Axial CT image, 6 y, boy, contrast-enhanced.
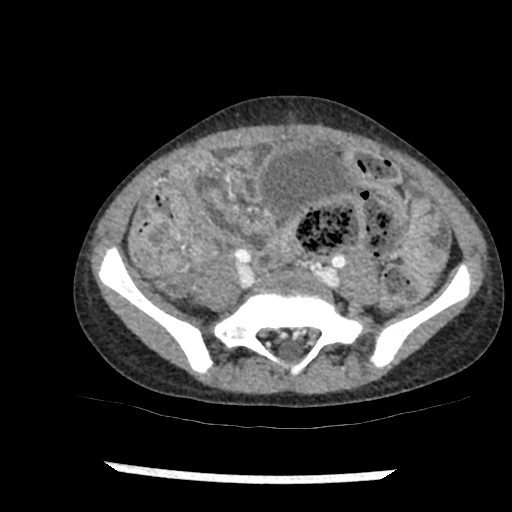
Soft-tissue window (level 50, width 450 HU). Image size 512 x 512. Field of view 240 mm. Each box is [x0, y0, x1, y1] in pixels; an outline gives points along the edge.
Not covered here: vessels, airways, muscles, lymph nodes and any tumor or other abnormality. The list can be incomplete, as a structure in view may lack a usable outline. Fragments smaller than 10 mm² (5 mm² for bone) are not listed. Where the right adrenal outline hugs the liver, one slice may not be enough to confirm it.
Outlined structures:
The small intestine is at outline 240,139 277,139 281,143 256,172 259,195 278,225 274,269 258,276 253,269 250,251 244,247 232,247 215,256 202,269 192,292 188,291 182,271 164,277 145,277 130,257 127,237 138,202 148,185 165,167 187,152; outline 404,170 432,197 445,215 451,229 451,246 443,272 436,286 423,297 421,288 403,260 410,219 408,201 402,192. Large intestine: outline 181,274 183,275 185,284 185,297 183,299 176,299 170,297 165,294 154,283 155,280; outline 352,145 390,158 402,171 400,193 407,206 408,219 401,260 420,295 416,302 400,311 382,313 378,309 378,270 361,249 337,253 325,262 299,258 277,264 274,260 283,224 322,200 344,196 355,189 357,180 344,151. The urinary bladder is at outline 288,143 320,144 336,150 352,170 354,187 347,193 320,199 291,218 276,218 259,190 258,174 266,160. Bones at outline 111,248 117,250 129,277 147,300 165,313 188,323 199,331 211,360 211,365 204,372 192,368 176,339 159,322 100,279 100,267 106,252; outline 264,293 283,297 317,297 333,306 341,317 358,322 362,329 350,343 337,341 322,346 311,360 293,373 292,368 307,356 322,334 318,328 260,328 255,334 256,339 277,361 244,345 229,347 214,332 217,324 235,313 249,298; outline 462,265 466,267 469,274 470,283 468,294 463,299 444,308 416,326 405,337 393,358 385,365 377,366 371,358 376,349 377,339 382,331 388,326 416,314 434,302 451,283. Skin surface: outline 276,95 324,98 361,112 431,160 476,208 497,250 504,283 504,305 493,339 470,365 428,386 386,399 325,407 256,407 206,403 147,390 117,372 91,344 76,313 74,274 84,238 105,200 142,161 188,128 233,104.